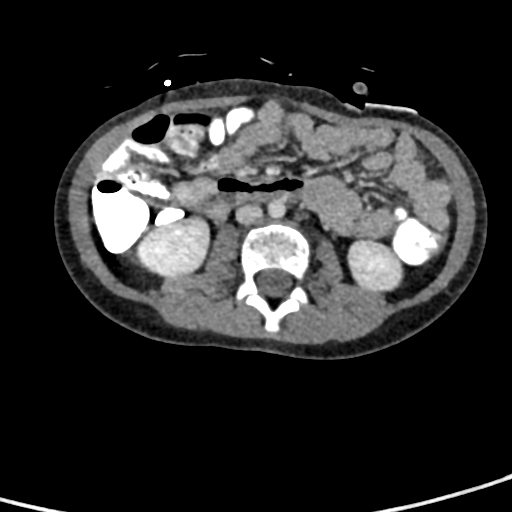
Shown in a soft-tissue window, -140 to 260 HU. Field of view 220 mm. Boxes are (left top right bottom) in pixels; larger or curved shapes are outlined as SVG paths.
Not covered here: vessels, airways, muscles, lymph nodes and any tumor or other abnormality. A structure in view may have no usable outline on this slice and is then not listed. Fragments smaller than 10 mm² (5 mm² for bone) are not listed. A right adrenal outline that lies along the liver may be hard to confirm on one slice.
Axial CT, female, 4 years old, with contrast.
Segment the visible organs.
| Label | Position |
|---|---|
| Large intestine | outline M106 177L123 182L133 195L145 201L149 209V217L142 233L128 249L120 253H111L106 249L92 211V187L98 180Z; (154 206 184 225); outline M241 105H247L253 109L255 113L253 119L243 123L233 134L227 135L219 145L213 144L210 140L208 131L210 123L214 119L224 117L231 108Z; outline M396 206L404 208L413 218L424 226L435 231L444 232L448 235L447 243L438 255L419 265H410L399 256L392 247L397 229V222L394 215Z |
| Small intestine | outline M271 99L285 110L308 113L317 124L386 126L394 131L395 138L378 150L368 151L359 146L348 154H333L329 160H318L308 156L295 134L288 130L281 140L260 145L241 168L218 177L262 181L289 175L308 180L325 173L332 174L356 193L363 212L391 206L395 223L391 236L339 235L329 225L321 223L320 216L309 210L303 201L286 195H280L271 202L234 206L218 226L210 218L180 205L155 207L133 193L116 176L103 175L94 179L100 165L132 128L157 113L192 109L220 114L210 120L196 157L174 154L162 142L160 146L164 154L175 163L151 160L135 151L130 154V162L162 180L169 191L175 181H193L200 176L218 179L205 173L186 172L180 165L190 162L199 167L207 152L216 150L228 136L232 137L242 126L253 121L259 108Z; outline M401 131L409 133L421 151L425 176L446 178L449 182L450 200L447 211L450 226L448 229L433 228L417 218L410 202L386 183L384 175L380 172H371L362 162L363 158L377 152L392 154Z |
| Right kidney | outline M188 216L203 218L209 228L207 251L200 266L190 273L176 277L163 276L146 268L137 255L141 240L156 228Z |
| Left kidney | (347 239 404 292) |
| Skeleton | outline M274 224L292 228L303 237L307 244V263L299 276L281 267H266L253 274L252 279L258 295L272 311L286 301L296 289H300L305 295V300L298 308L282 316L277 323V328L271 331L266 327L265 316L240 297L238 292L246 278L242 264V249L249 233Z |
| Outer skin contour | outline M226 78H253L309 86L332 94L356 110L384 108L419 114L457 143L481 183L487 208V231L481 258L471 280L446 311L410 337L378 351L343 359H302L258 351L176 345L151 339L119 325L82 294L62 260L54 229L56 192L68 161L99 126L114 116L170 88Z |